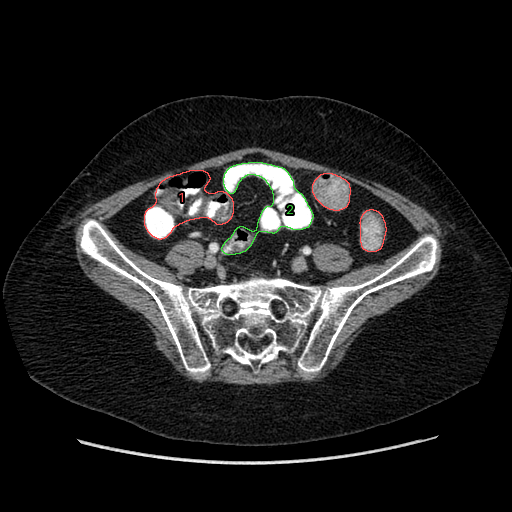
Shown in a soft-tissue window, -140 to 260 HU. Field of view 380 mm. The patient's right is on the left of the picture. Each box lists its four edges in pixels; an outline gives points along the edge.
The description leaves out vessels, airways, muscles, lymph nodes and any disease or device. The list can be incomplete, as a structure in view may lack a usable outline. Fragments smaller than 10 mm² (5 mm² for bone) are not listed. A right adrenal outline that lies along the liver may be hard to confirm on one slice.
Axial CT image, 13 y, female, IV and oral contrast given.
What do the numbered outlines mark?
1: large intestine
2: small intestine
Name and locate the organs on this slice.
[{"structure": "large intestine", "location": ["outline (189, 170) (203, 170) (208, 173) (210, 179) (204, 188) (207, 192) (223, 191) (232, 198) (231, 218) (222, 224) (216, 224) (207, 217) (190, 219) (175, 226) (164, 238) (158, 239) (152, 236) (144, 225) (144, 214) (156, 201) (156, 188) (165, 178)", "left=312, top=173, right=350, bottom=210", "left=359, top=209, right=386, bottom=251"]},
{"structure": "small intestine", "location": ["outline (248, 162) (262, 162) (284, 168) (293, 180) (294, 187) (305, 198) (313, 217) (309, 226) (302, 229) (281, 226) (274, 233) (259, 231) (245, 251) (226, 254) (221, 247) (234, 230) (239, 226) (255, 230) (262, 210) (273, 202) (272, 190) (258, 175) (248, 174) (243, 177) (233, 193) (225, 189) (223, 177) (226, 170) (233, 165)"]},
{"structure": "bones", "location": ["outline (91, 220) (99, 225) (136, 267) (157, 280) (181, 288) (199, 343) (209, 361) (208, 368) (203, 371) (188, 369) (153, 296) (137, 282) (84, 250) (81, 246) (83, 227)", "outline (276, 279) (319, 290) (320, 294) (306, 317) (306, 331) (297, 347) (291, 353) (279, 350) (255, 374) (250, 363) (240, 362) (225, 350) (217, 352) (189, 298) (189, 292) (191, 288) (202, 290) with a hole (224, 298) (238, 305) (233, 316) (227, 316) (219, 309) with a hole (273, 299) (282, 301) (286, 308) (286, 314) (280, 320) (271, 313) (269, 306) with a hole (244, 333) (252, 337) (267, 334) (272, 341) (261, 352) (252, 354) (238, 343) (238, 338)", "outline (426, 237) (432, 238) (436, 243) (435, 260) (431, 269) (367, 293) (352, 308) (321, 368) (317, 371) (301, 368) (298, 361) (323, 313) (322, 299) (326, 293) (330, 295) (329, 289) (355, 286) (372, 280) (393, 266)"]},
{"structure": "skin surface", "location": ["outline (205, 95) (258, 99) (318, 96) (338, 100) (389, 122) (411, 137) (434, 160) (511, 265) (510, 292) (499, 332) (481, 375) (472, 385) (412, 417) (346, 437) (285, 447) (220, 447) (155, 435) (71, 403) (32, 377) (18, 349) (2, 296) (2, 283) (21, 243) (84, 167) (124, 127) (169, 102)"]}]